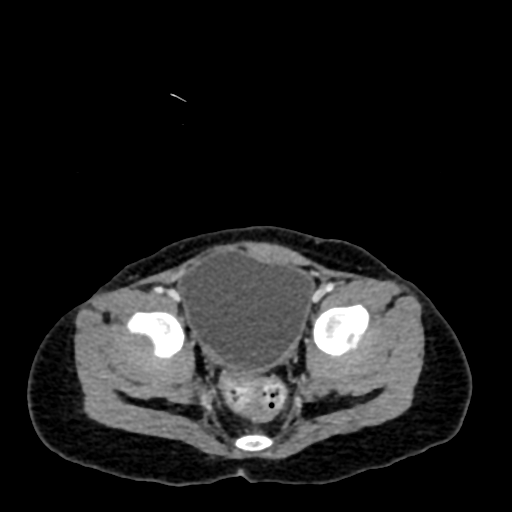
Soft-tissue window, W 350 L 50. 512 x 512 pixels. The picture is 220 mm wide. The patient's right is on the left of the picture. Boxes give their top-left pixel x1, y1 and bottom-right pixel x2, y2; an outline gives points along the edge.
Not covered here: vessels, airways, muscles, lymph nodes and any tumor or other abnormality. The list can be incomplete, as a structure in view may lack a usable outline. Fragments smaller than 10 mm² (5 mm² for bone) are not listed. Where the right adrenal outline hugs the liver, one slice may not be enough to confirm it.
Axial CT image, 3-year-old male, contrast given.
Anatomy:
| Organ or tissue | Where |
|---|---|
| Bladder | outline [225, 248, 244, 250, 296, 266, 313, 279, 311, 302, 294, 351, 287, 359, 267, 369, 240, 370, 211, 358, 201, 348, 186, 318, 178, 288, 179, 278, 195, 262] |
| Rectum | outline [225, 368, 252, 373, 270, 373, 282, 380, 287, 387, 287, 397, 276, 416, 270, 421, 256, 423, 242, 417, 231, 409, 224, 400, 219, 386, 220, 376] |
| Bone | x1=128 y1=312 x2=183 y2=357; x1=236 y1=436 x2=271 y2=449; x1=314 y1=305 x2=368 y2=355 |
| Body surface (skin) | outline [254, 225, 278, 226, 357, 245, 428, 297, 457, 336, 471, 374, 469, 405, 457, 431, 439, 445, 401, 461, 318, 485, 232, 479, 194, 486, 168, 486, 95, 471, 72, 463, 49, 449, 32, 424, 27, 385, 35, 353, 51, 327, 132, 262, 189, 236] |